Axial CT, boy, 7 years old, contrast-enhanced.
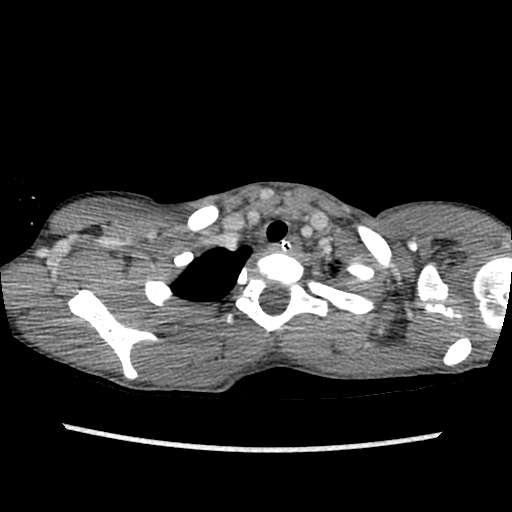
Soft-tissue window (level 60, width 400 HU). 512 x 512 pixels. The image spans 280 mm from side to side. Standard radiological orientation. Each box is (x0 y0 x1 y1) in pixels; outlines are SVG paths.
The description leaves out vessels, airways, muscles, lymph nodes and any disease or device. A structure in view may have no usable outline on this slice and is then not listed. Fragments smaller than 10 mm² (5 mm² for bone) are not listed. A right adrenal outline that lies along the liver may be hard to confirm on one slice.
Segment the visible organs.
Right lung: outline M241 246L249 247L251 252L241 268L235 284L223 298L217 301H192L184 299L173 292L172 284L189 264L203 253L218 247L234 252Z
Spinal canal: (261 287 288 313)
Esophagus: (278 239 294 252)
Left lung: (328 262 338 275)
Bones: outline M82 290L90 291L120 325L125 328L149 332L156 338L154 340H139L131 345L129 358L136 372L135 377L130 378L125 375L122 363L113 348L87 320L71 311L68 302L78 294L77 291Z; (145 281 170 305); (174 251 193 266); (188 206 217 230); outline M273 253H283L294 258L301 265L302 273L294 283L309 296L325 301L327 304L325 315L300 312L284 322L281 328L267 330L237 307L236 301L240 297L246 298L250 302L253 301L243 293L250 278H252L261 280L265 285L258 296V304L265 313L278 316L287 309L292 286L271 279L259 270L258 261Z; (238 268 247 283); outline M312 282L358 295L366 301L370 302L372 306L364 313L355 314L348 309L338 307L327 298L314 293L309 286V284Z; (348 262 373 280); outline M361 227L367 228L376 233L388 245L390 255L386 264L380 263L363 242L360 235Z; (418 266 447 301); (425 303 460 317); (444 338 471 364); (473 257 511 328)
Skin surface: outline M267 181L313 186L371 212L416 201L460 202L481 208L508 224L511 235L510 303L488 359L475 369L450 375L347 380L276 368L246 377L230 388L214 393L141 391L45 357L21 342L12 330L1 300V265L22 252L51 212L68 198L85 192L117 190L163 202H178Z